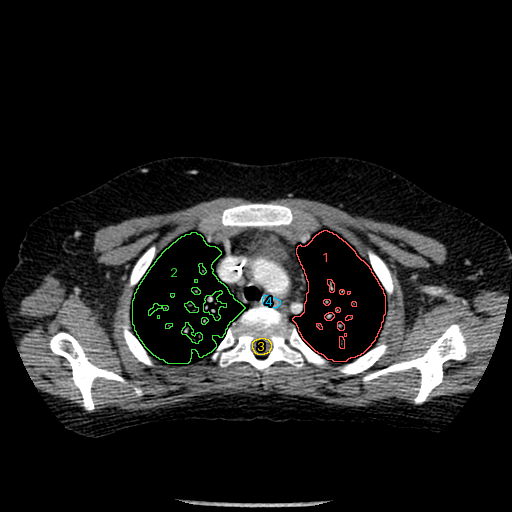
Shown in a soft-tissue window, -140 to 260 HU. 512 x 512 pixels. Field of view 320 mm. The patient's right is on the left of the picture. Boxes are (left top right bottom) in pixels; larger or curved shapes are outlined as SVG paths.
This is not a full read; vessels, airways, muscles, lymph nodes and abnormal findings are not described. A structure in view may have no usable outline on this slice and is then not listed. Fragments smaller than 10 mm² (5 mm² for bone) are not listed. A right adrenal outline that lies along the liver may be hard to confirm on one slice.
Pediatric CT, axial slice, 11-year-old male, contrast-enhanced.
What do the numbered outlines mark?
1: left lung
2: right lung
3: vertebral canal
4: esophagus
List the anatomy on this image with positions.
| Structure | Location |
|---|---|
| Vertebral canal | outline M259 338H265L270 341L271 348L269 352L264 354H257L254 352L252 348V342Z |
| Right lung | outline M191 232L200 234L208 245L221 251L211 265L212 272L245 308L229 323L222 337L212 336L216 347L211 352L199 357L192 349L188 363H167L153 355L136 334L132 324V300L138 285L161 253L178 238Z with a hole M220 290L222 292L216 299L226 306L219 307L220 317L216 320L203 310V304L207 295Z with a hole M189 301L198 308L196 312H190L184 305Z with a hole M186 322L193 330L192 335L198 332L202 335L197 343L181 332Z |
| Left lung | outline M323 230L336 234L355 251L369 266L385 295V314L375 340L363 353L346 361H333L315 351L302 338L292 320L304 311L308 291L296 248L300 244L306 245Z |
| Esophagus | (262 295 280 308) |
| Bone | outline M60 333L70 335L79 344L87 360L93 366L112 372L121 378V380H115L102 376H96L93 379L90 388V395L93 403V408L91 409L87 408L84 404L82 393L74 382L72 368L69 361L64 356L55 353L50 347L51 340Z; outline M126 330L141 345L149 363H145L139 360L131 351L126 342L124 334Z; outline M151 249H153L154 251L151 261L141 276L134 283H132L130 280L136 264Z; (220 330 233 348); outline M294 330L299 338L319 357L321 360L319 363H313L306 357L303 359L304 365L299 369H295L291 363L284 359L276 360L262 368H258L248 361L243 360L234 361L228 365H221L220 363L222 354L233 349L238 344V339L243 335L251 338L250 349L254 357L257 360H265L273 349L272 338L281 337L283 338V342L287 345L290 343V337Z; outline M253 204L285 207L289 209L291 213V220L289 223L268 225L264 227H261L257 224H255L254 226L248 225L245 227H239L237 225H225L222 222V216L226 210L238 206H247Z; outline M261 306L275 310L279 314L278 320L274 323L269 324L265 323L263 319H259L256 321H250L245 319L243 320V316L245 313L253 308Z; outline M380 345L385 347L383 353L370 366L357 373L344 372V370L349 365L354 363L359 358Z; outline M454 324L457 325L463 337L465 356L462 359L450 358L442 364L441 381L429 391L424 400L416 401L421 387L422 375L421 371L415 366L407 369L389 371L365 380L367 376L375 372L395 364L424 356L430 347Z; outline M370 256H375L378 258L386 267L389 272L393 286L391 291H389L384 286L372 267L370 262Z |
| Body surface (skin) | outline M172 156H200L246 164H274L323 156L364 160L399 174L432 196L467 212L507 240L511 249L510 298L499 334L479 380L450 421L440 429L428 430L347 421L185 419L138 425L102 437H87L68 428L42 396L24 364L1 296L2 285L15 265L28 227L36 218L130 168Z |